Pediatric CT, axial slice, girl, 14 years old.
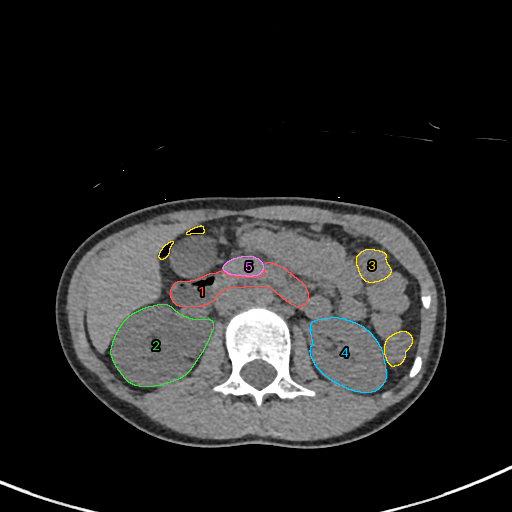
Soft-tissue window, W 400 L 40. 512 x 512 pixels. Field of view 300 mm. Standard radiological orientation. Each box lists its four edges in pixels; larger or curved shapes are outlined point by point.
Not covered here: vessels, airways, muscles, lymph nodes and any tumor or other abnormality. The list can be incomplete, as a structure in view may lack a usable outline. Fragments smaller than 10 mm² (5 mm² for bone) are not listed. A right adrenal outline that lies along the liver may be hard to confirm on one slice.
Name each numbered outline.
1: duodenum
2: right kidney
3: large intestine
4: left kidney
5: pancreas
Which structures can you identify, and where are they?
Spinal canal: left=242, top=361, right=274, bottom=387
Liver: outline (160, 223) (198, 223) (160, 248) (157, 254) (162, 286) (159, 297) (129, 312) (102, 353) (93, 343) (86, 324) (88, 293) (96, 266) (114, 243)
Gallbladder: left=169, top=235, right=217, bottom=278
Pancreas: left=222, top=256, right=263, bottom=276
Duodenum: outline (266, 262) (272, 262) (283, 267) (305, 285) (308, 298) (304, 304) (295, 306) (266, 286) (229, 287) (222, 290) (213, 301) (200, 306) (179, 306) (170, 297) (170, 289) (177, 281) (194, 280) (218, 271) (231, 276) (256, 277) (263, 273)
Small intestine: outline (253, 226) (274, 232) (290, 231) (320, 241) (338, 241) (365, 283) (381, 282) (396, 271) (403, 274) (407, 278) (404, 293) (410, 304) (399, 315) (401, 329) (382, 338) (374, 327) (370, 303) (364, 293) (354, 297) (366, 308) (367, 317) (363, 320) (342, 315) (312, 318) (298, 310) (314, 294) (333, 302) (342, 296) (332, 297) (286, 265) (240, 248) (240, 234)
Large intestine: left=158, top=241, right=173, bottom=259; left=186, top=225, right=204, bottom=234; left=356, top=249, right=391, bottom=282; left=384, top=331, right=412, bottom=366
Right kidney: outline (157, 304) (167, 304) (189, 318) (208, 318) (213, 322) (213, 329) (203, 351) (185, 375) (160, 385) (134, 385) (115, 366) (110, 354) (112, 341) (129, 315)
Left kidney: outline (330, 317) (344, 318) (363, 326) (378, 342) (383, 353) (386, 378) (375, 391) (360, 392) (343, 387) (325, 376) (314, 364) (309, 351) (312, 343) (310, 324) (314, 320)
Bones: outline (255, 308) (272, 312) (284, 322) (290, 345) (289, 377) (296, 384) (312, 391) (313, 395) (300, 394) (282, 398) (275, 392) (267, 392) (258, 404) (250, 393) (225, 394) (215, 389) (225, 383) (232, 373) (232, 361) (226, 342) (227, 327) (237, 315) with a hole (258, 356) (277, 370) (275, 379) (260, 391) (247, 384) (239, 375) (242, 365); left=410, top=357, right=421, bottom=376; left=422, top=296, right=430, bottom=307
Skin surface: outline (213, 196) (294, 196) (350, 202) (389, 212) (417, 233) (441, 276) (446, 324) (441, 355) (430, 381) (399, 416) (365, 437) (330, 447) (295, 448) (257, 443) (197, 447) (166, 441) (142, 431) (111, 410) (82, 382) (64, 354) (56, 325) (58, 284) (71, 256) (96, 231) (126, 214) (173, 200)